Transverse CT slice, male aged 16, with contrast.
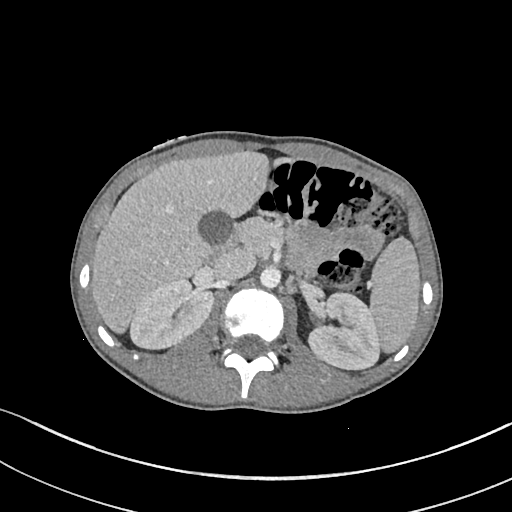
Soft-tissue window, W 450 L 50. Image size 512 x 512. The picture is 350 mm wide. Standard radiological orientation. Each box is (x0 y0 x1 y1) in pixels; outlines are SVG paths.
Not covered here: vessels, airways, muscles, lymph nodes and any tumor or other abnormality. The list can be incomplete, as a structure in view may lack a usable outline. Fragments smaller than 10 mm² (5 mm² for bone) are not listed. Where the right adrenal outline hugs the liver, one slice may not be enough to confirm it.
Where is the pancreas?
Outline M252 216H258L272 223L278 224L283 228V240L281 242L273 240L269 242L268 244L271 247V254L267 259L253 254L245 248L240 241V227L243 221Z.
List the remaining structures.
- Spinal canal: outline M245 335H253L262 340L264 348L259 355L248 358L238 352L236 348L237 341L240 337Z
- Liver: outline M236 152H259L267 157L266 182L261 194L236 217L217 206L202 211L193 226L195 235L210 252L199 267L190 277L170 279L153 286L136 304L127 327L119 333L113 331L96 307L92 274L97 240L121 197L141 178L168 162Z; (274 157 290 164)
- Gallbladder: outline M213 208L224 210L231 216L233 221V226L229 238L224 244L216 247H211L203 242L196 232V223L200 216L204 212Z
- Spleen: outline M400 237L410 242L417 260L418 315L408 341L399 349L385 353L381 349L376 323L370 311L371 276L379 255L389 243Z
- Duodenum: outline M236 221L241 222L238 230L239 243L230 250L223 253L214 262L212 266H209L206 264V259L217 249L224 246L228 242L232 235L234 223Z
- Small intestine: outline M289 223L301 224L319 230L357 228L366 225L385 236V240L370 260L358 248L343 246L337 251L334 259L320 261L315 267L314 275L308 277L292 270L286 264V227Z
- Large intestine: outline M292 160H306L363 176L388 194L400 208L404 218L400 232L391 237L367 224L319 228L258 209L256 202L266 188L270 166Z; outline M343 248H353L357 250L365 260L366 267L364 271L363 289L360 294L326 287L318 277L317 268L319 264L325 261L337 260L338 254Z
- Right kidney: outline M180 279L188 280L195 289H206L213 294L214 301L208 316L192 333L170 347L161 349L139 347L132 341L129 333L139 303L156 286Z
- Left kidney: outline M336 292L353 294L368 308L379 343L377 360L369 367L347 370L330 365L319 359L308 344V335L316 327L332 325L339 328L341 326L337 319L331 318L327 313L328 297Z
- Bones: (80 265 89 287); (98 326 113 346); outline M269 352H272L277 360V362L273 364V369L268 371L261 370L257 372L250 382L247 390V395L244 398L242 397V382L240 374L234 367L226 366L224 364V360L230 354L236 353L249 363L260 356L268 357Z; outline M253 288L274 296L282 308L283 323L281 329L270 341L265 340L256 333H244L234 336L226 325L225 310L230 299L234 294L243 289Z; (394 346 407 360); (423 283 432 304)
- Skin surface: outline M215 131L327 140L385 166L414 189L435 240L443 293L439 316L427 344L414 362L396 378L374 391L318 411L278 413L246 408L196 409L150 393L113 368L92 347L78 320L70 286L74 247L88 208L109 179L129 161L168 140Z